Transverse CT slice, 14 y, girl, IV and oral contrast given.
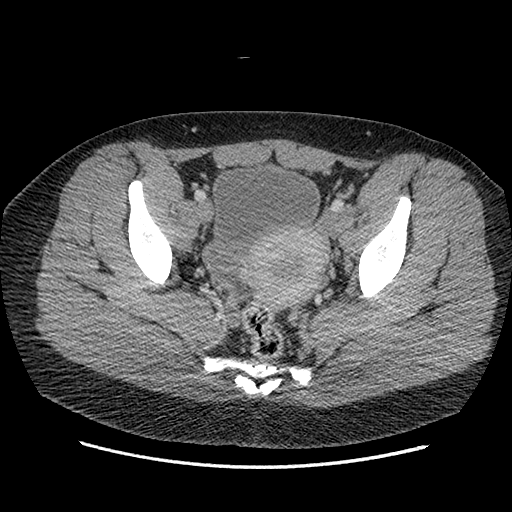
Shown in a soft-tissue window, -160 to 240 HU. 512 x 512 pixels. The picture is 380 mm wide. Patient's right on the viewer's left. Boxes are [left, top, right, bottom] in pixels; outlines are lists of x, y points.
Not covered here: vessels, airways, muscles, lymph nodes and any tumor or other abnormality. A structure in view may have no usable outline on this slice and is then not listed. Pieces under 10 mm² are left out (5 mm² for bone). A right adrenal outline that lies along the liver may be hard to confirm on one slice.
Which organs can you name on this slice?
Large intestine, urinary bladder and uterus and cervix.
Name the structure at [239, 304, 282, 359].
Large intestine.
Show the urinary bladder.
Outline 263,163 283,166 314,184 319,191 317,216 310,222 285,227 258,242 238,260 235,282 232,285 218,284 210,277 200,254 214,235 214,184 228,169.
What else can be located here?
- Uterus and cervix: outline 303,224 316,226 328,238 329,264 319,287 305,299 291,304 272,303 251,291 243,291 244,267 254,246 272,233
- Skeleton: outline 136,180 142,184 144,202 148,213 168,241 171,249 172,264 163,283 150,283 151,280 136,263 130,250 128,224 131,208 128,188; outline 206,358 218,359 217,360 219,362 223,360 231,360 241,364 250,364 253,368 258,365 264,365 266,369 269,366 273,366 275,367 276,371 263,376 254,376 239,367 231,367 228,365 220,370 208,371 204,368; outline 239,375 251,380 258,389 261,385 269,380 279,379 280,381 275,388 265,395 261,391 258,391 256,393 248,393 243,389 242,386 239,386 236,383 235,379; [290, 368, 310, 384]; outline 402,196 408,198 411,205 406,226 405,251 401,265 390,282 375,295 365,297 359,281 359,259 365,246 390,221
- Outer skin contour: outline 220,110 313,112 394,124 456,149 498,185 510,218 510,293 487,363 470,394 454,413 411,431 365,443 322,449 265,450 236,445 175,443 132,435 66,409 38,389 18,349 1,292 1,218 7,205 53,161 98,134 155,116